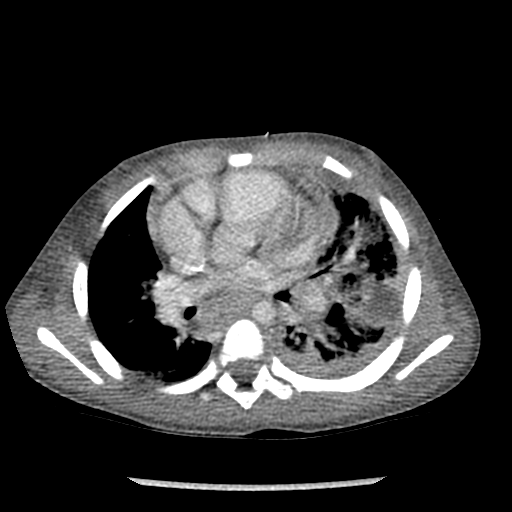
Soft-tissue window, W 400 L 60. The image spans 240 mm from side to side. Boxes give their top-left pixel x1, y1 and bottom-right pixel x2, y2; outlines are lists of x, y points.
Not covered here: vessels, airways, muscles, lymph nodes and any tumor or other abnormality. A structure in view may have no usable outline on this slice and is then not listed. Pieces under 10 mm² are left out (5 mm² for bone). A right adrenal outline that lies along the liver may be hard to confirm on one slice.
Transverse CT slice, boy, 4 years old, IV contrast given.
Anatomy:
[{"structure": "spinal canal", "location": ["outline [238, 359, 247, 360, 254, 365, 255, 375, 251, 381, 239, 381, 230, 374, 230, 367]"]},
{"structure": "right lung", "location": ["outline [145, 190, 149, 193, 145, 206, 145, 229, 159, 267, 153, 275, 138, 283, 141, 288, 139, 299, 152, 304, 152, 317, 160, 328, 172, 331, 170, 340, 175, 357, 187, 343, 194, 349, 200, 342, 208, 344, 206, 359, 186, 377, 176, 375, 178, 369, 172, 366, 176, 360, 174, 356, 171, 359, 160, 358, 151, 366, 135, 368, 125, 365, 100, 338, 90, 314, 88, 276, 94, 252, 110, 225]"]},
{"structure": "left lung", "location": ["outline [335, 192, 351, 192, 360, 196, 377, 213, 385, 225, 395, 253, 394, 273, 378, 279, 367, 271, 367, 264, 361, 261, 357, 255, 362, 244, 362, 237, 359, 233, 348, 243, 341, 254, 334, 255, 325, 261, 322, 259, 334, 239, 339, 224, 339, 214, 332, 198]", "x1=344 y1=274 x2=358 y2=284"]},
{"structure": "heart", "location": ["outline [242, 168, 275, 168, 294, 179, 308, 193, 321, 214, 325, 226, 323, 242, 306, 263, 283, 274, 233, 285, 194, 285, 178, 272, 166, 253, 160, 230, 162, 214, 174, 194, 187, 182]"]},
{"structure": "thymus", "location": ["outline [167, 183, 171, 185, 172, 192, 163, 202, 158, 216, 158, 236, 162, 256, 152, 237, 149, 228, 148, 209, 154, 192, 161, 185]"]},
{"structure": "esophagus", "location": ["outline [233, 300, 244, 301, 249, 307, 248, 311, 240, 318, 231, 323, 217, 325, 210, 323, 208, 321, 207, 313, 212, 306, 217, 303]"]},
{"structure": "skeleton", "location": ["outline [40, 327, 43, 327, 51, 332, 74, 357, 89, 370, 94, 372, 102, 380, 102, 382, 98, 384, 95, 383, 68, 358, 58, 351, 42, 343, 37, 335, 37, 331]", "outline [80, 262, 86, 267, 87, 306, 85, 315, 83, 317, 78, 313, 73, 296, 74, 274]", "outline [94, 340, 99, 342, 116, 361, 121, 371, 120, 378, 118, 379, 110, 375, 99, 364, 90, 345, 90, 342]", "outline [150, 177, 153, 177, 154, 181, 148, 183, 103, 227, 102, 224, 112, 206, 135, 185]", "outline [212, 361, 215, 364, 215, 368, 217, 371, 216, 373, 211, 379, 198, 388, 186, 393, 175, 394, 163, 390, 167, 387, 185, 382, 197, 376]", "outline [264, 365, 269, 374, 275, 380, 283, 385, 287, 385, 290, 387, 292, 392, 287, 398, 280, 398, 267, 388, 265, 388, 251, 405, 248, 408, 245, 408, 217, 385, 219, 379, 225, 373, 227, 373, 236, 384, 234, 390, 236, 392, 254, 392, 255, 390, 252, 383, 257, 377, 259, 370]", "outline [243, 319, 252, 322, 259, 331, 262, 337, 262, 351, 254, 358, 238, 357, 232, 361, 229, 360, 223, 365, 220, 357, 223, 353, 222, 350, 226, 334, 233, 324]", "x1=228 y1=153 x2=252 y2=167", "outline [400, 337, 403, 338, 402, 346, 392, 364, 374, 382, 359, 390, 349, 392, 324, 390, 298, 391, 289, 381, 274, 374, 271, 369, 272, 358, 276, 357, 284, 366, 297, 374, 316, 379, 341, 379, 362, 370, 395, 339]", "x1=323 y1=156 x2=351 y2=177", "outline [381, 196, 393, 205, 404, 222, 408, 233, 408, 245, 406, 248, 404, 248, 399, 242, 398, 238, 383, 213, 379, 201, 379, 198]", "outline [443, 335, 452, 336, 450, 342, 443, 349, 417, 365, 403, 378, 398, 379, 396, 377, 396, 375, 400, 371, 409, 365, 430, 344]", "outline [413, 268, 416, 268, 419, 271, 421, 291, 415, 313, 411, 319, 406, 323, 403, 317, 403, 298, 409, 273]"]},
{"structure": "outer skin contour", "location": ["outline [279, 132, 325, 133, 360, 144, 379, 156, 409, 189, 442, 244, 477, 316, 479, 348, 467, 374, 436, 399, 371, 423, 330, 431, 267, 432, 239, 438, 196, 437, 154, 431, 70, 401, 38, 382, 26, 367, 16, 344, 8, 318, 8, 303, 19, 281, 76, 200, 120, 162, 152, 148, 183, 140]"]}]